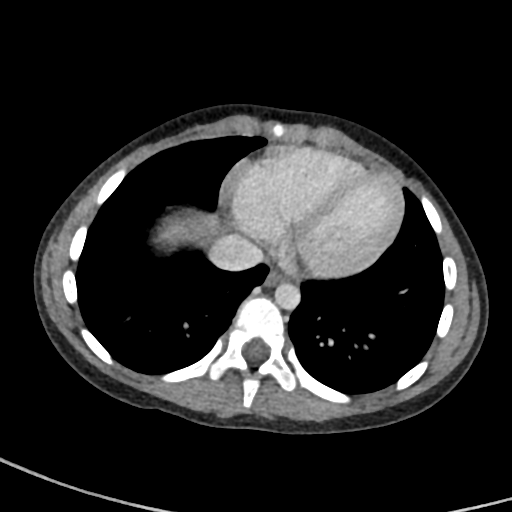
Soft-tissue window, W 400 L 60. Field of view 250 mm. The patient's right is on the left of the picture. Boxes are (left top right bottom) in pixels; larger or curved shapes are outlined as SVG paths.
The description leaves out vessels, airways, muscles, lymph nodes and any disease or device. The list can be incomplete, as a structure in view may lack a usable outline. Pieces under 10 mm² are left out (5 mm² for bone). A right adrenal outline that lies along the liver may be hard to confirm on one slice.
Axial CT image, girl, 5 years old, with contrast.
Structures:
The spinal canal is at (244 341 268 364). Right lung at outline M229 136L261 138L264 143L240 157L225 172L213 206L185 197L156 203L137 227L141 256L155 270L168 273L188 266L195 259L204 260L224 272H244L260 265L265 266L267 272L263 280L238 303L229 324L204 355L188 365L163 373L137 371L119 361L98 340L82 315L76 274L88 231L104 203L141 164L183 144Z with a hole M183 319L190 324L192 336L188 340L181 329Z. Left lung: outline M405 192H410L421 205L441 257L443 302L435 332L419 360L384 387L359 393L335 389L317 379L300 362L288 330L290 317L302 303L303 285L331 288L365 272L382 257L395 242L404 223Z with a hole M317 333L323 340L330 335L336 343L332 348H320L314 337Z with a hole M353 341H365L370 350H355L351 344Z. Heart at outline M280 145L309 146L354 158L385 172L398 185L403 202L398 229L389 244L365 267L336 277L290 275L230 221L221 200L227 176L250 155Z. Esophagus: (266 271 283 285). Liver: (154 210 230 250). Bones at (63 272 76 301); (70 228 85 258); (83 331 109 362); (98 171 123 201); outline M258 298L268 300L281 317V354L290 371L295 372V367L288 358L292 351L301 367L311 377L342 394L346 398L344 401L325 399L304 387L297 378L292 389H285L273 375L262 373L260 367L270 357L271 349L259 336L250 338L241 348L244 368L227 367L216 378H213L208 370L180 381L166 380L168 374L198 362L218 342L221 348L213 360L215 362L222 356L231 334L238 326L243 307Z; (244 380 257 405); (398 363 425 388); (423 199 441 230); (438 306 452 336); (444 258 455 288). The skin surface is at outline M222 104H257L319 112L353 121L403 150L443 194L479 259L487 288L488 314L476 357L460 381L439 401L401 421L356 431L290 434L212 427L120 401L89 383L57 351L42 324L34 295L36 253L57 209L91 171L138 136L188 112Z.